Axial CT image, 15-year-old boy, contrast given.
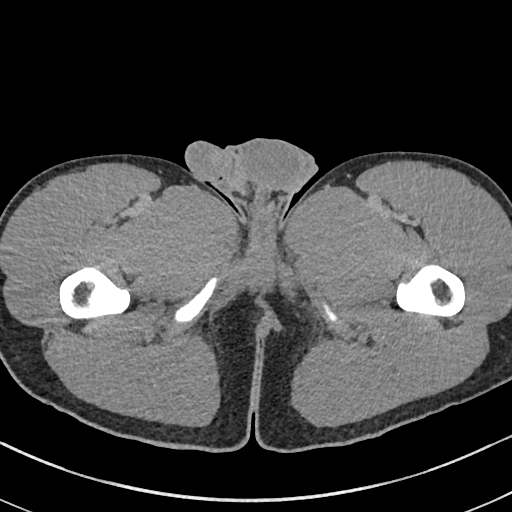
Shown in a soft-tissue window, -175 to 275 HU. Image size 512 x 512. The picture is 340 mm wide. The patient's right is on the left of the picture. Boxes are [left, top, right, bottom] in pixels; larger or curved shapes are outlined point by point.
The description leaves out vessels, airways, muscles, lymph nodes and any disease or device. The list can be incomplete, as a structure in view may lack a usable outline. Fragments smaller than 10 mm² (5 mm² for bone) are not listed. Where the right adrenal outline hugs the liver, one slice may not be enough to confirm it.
On this slice:
[{"structure": "gonad (testis)", "location": ["[242, 140, 300, 188]"]},
{"structure": "skeleton", "location": ["outline 84,267 94,267 117,287 127,290 130,299 123,311 102,316 75,318 62,309 59,298 59,288 62,282 68,276", "outline 212,278 216,279 215,285 211,294 201,309 190,320 178,321 175,317 177,311 192,300", "[325, 307, 335, 320]", "outline 427,265 437,265 452,273 461,281 464,287 464,303 451,316 407,311 398,304 396,299 397,287 401,283 409,282"]},
{"structure": "outer skin contour", "location": ["outline 259,138 282,140 301,148 322,170 377,152 426,152 449,156 476,167 510,196 510,383 373,439 297,453 270,451 254,442 225,453 147,445 99,431 25,392 0,360 0,214 12,197 39,173 69,160 104,154 137,154 175,162 196,142 228,146"]}]